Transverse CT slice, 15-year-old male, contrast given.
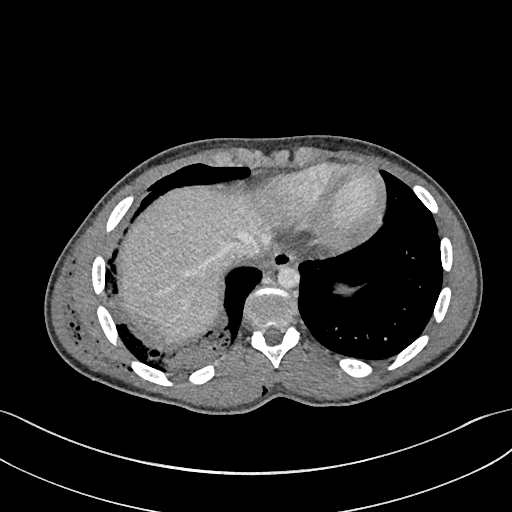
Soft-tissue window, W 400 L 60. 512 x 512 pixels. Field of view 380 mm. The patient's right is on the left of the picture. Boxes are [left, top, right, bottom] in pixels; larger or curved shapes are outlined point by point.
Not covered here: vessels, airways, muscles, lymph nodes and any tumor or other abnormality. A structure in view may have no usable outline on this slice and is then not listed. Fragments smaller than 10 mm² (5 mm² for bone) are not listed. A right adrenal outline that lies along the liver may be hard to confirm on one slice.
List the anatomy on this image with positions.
| Organ or tissue | Where |
|---|---|
| Vertebral canal | outline 270,328 279,330 280,338 278,341 270,342 266,340 264,334 |
| Right lung | outline 193,164 204,164 212,168 245,168 247,169 248,173 241,178 234,177 231,179 214,181 212,183 193,183 190,185 172,187 153,198 143,208 141,208 143,200 152,191 149,188 153,184 166,176 169,176 180,169; outline 237,268 255,268 260,272 261,277 243,300 243,307 241,309 239,324 237,327 234,328 235,331 232,331 232,328 228,326 230,318 224,306 224,301 226,299 226,279 228,275 |
| Left lung | outline 382,172 407,186 431,213 439,239 441,286 421,332 400,351 381,359 368,359 333,351 312,334 298,308 299,266 308,260 314,262 345,254 367,242 383,226 388,192 with a hole 336,280 353,285 369,283 353,298 345,300 330,292 331,283 |
| Heart | outline 334,161 374,169 384,184 385,204 381,219 371,235 353,247 326,255 301,247 276,233 262,212 256,194 259,184 266,178 |
| Esophagus | outline 277,247 285,248 295,253 295,261 290,266 274,269 270,267 267,262 268,255 273,249 |
| Liver | outline 190,186 231,186 249,190 277,241 260,259 234,265 227,271 223,279 219,317 207,333 181,349 165,351 143,342 122,315 118,302 118,255 132,227 154,201 172,190 |
| Spleen | outline 338,284 359,286 359,288 351,293 344,294 334,291 335,287 |
| Bone | outline 98,256 102,258 104,261 105,272 104,286 99,293 96,293 92,284 91,269 94,260; outline 100,306 107,310 114,323 117,333 115,344 113,344 106,337 99,322 97,310; outline 127,197 132,198 131,204 117,224 108,231 106,229 106,225 110,214 113,209; outline 135,361 154,368 156,370 159,370 164,374 167,380 171,383 171,385 161,385 144,379 134,371 132,367 132,362; outline 208,365 211,365 213,367 214,374 207,381 201,384 195,384 190,380 190,376 195,371; outline 290,327 294,328 299,333 299,338 297,343 285,352 281,357 278,366 275,367 271,360 262,351 255,348 252,345 251,337 255,331 259,331 261,332 265,343 268,346 279,345 282,342 285,333; [256, 288, 287, 295]; outline 343,359 354,359 363,362 371,368 371,371 367,375 362,377 354,377 347,373 341,367 340,361; outline 422,336 427,336 428,339 426,344 406,362 393,369 389,369 389,367 396,360 398,355; outline 415,186 422,187 431,195 437,205 437,211 433,212 424,204 415,193; outline 444,288 448,288 450,290 450,300 446,312 441,321 439,322 436,320 434,315 434,308 440,293; outline 444,238 447,238 449,240 452,247 452,263 451,267 448,270 446,270 442,265 440,246 441,241 |
| Body surface (skin) | outline 312,135 354,138 400,155 430,176 461,213 479,256 481,301 471,331 446,361 413,381 358,403 320,406 276,397 249,411 220,415 200,413 127,393 87,377 63,359 46,328 44,303 48,282 58,258 76,230 122,177 152,156 188,142 213,138 284,139 |